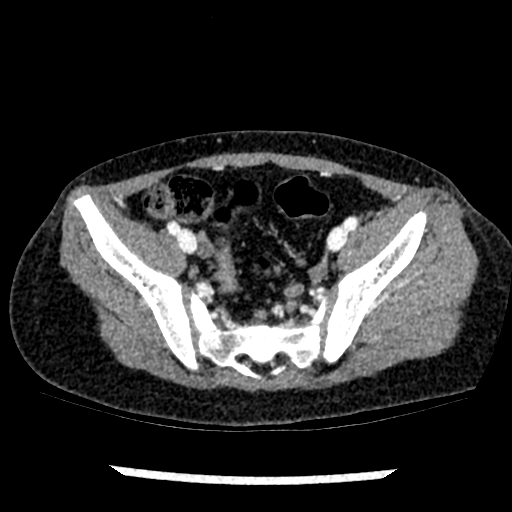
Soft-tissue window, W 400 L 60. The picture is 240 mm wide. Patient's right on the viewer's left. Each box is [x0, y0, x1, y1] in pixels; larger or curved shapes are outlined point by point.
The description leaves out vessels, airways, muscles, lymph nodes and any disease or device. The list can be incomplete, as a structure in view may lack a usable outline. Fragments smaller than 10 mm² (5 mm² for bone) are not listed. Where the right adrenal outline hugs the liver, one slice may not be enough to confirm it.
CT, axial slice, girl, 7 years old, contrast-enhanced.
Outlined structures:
The large bowel is at outline 177,174 191,174 212,185 212,211 224,200 235,180 250,178 259,184 259,207 241,213 229,228 233,266 241,291 222,294 210,279 218,269 214,241 220,234 212,225 211,211 204,220 185,224 172,218 153,219 142,211 144,190 164,183; [253, 253, 272, 276]; outline 299,174 306,175 314,187 327,193 329,196 331,208 325,216 320,218 309,217 291,219 284,215 275,204 272,195 274,188 286,179. The bone is at outline 85,195 89,195 112,231 133,254 148,267 173,278 181,287 196,368 188,367 171,350 143,296 97,250 86,223 73,203; outline 193,293 205,305 211,321 221,332 260,325 270,328 304,328 312,324 314,313 324,298 326,307 318,324 319,352 304,367 296,365 282,350 265,361 253,359 243,352 233,357 238,364 244,365 258,377 244,375 230,365 219,365 199,350 201,333 194,323 190,308; [273, 367, 283, 374]; outline 419,212 425,214 426,221 413,257 369,305 350,344 334,361 328,361 323,352 328,333 327,323 338,297 338,284 347,274 374,258 407,221. The body surface (skin) is at outline 234,130 320,132 399,152 445,176 481,213 510,236 510,302 487,362 468,389 447,397 334,419 229,427 171,421 114,409 62,391 32,369 22,355 12,330 11,285 24,249 65,187 93,166 127,152 177,138.